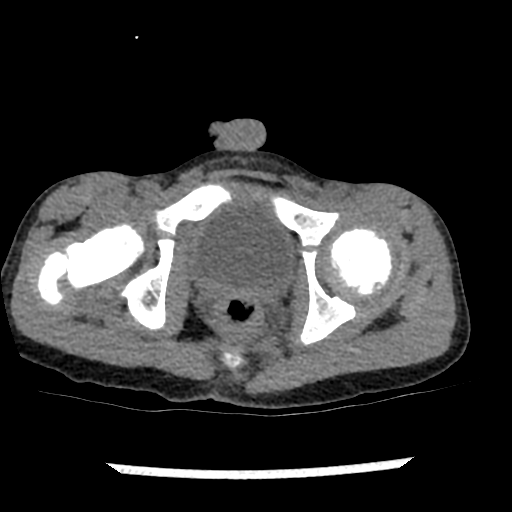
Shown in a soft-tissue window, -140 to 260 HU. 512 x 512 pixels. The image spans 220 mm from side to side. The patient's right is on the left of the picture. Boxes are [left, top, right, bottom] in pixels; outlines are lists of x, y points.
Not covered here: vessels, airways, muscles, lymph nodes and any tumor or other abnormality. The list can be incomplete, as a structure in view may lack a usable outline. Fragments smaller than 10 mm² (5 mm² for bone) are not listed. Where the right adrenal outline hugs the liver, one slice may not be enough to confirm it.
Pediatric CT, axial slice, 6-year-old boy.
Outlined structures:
The bladder is at outline 239,194 267,197 292,241 291,279 286,288 273,297 216,293 202,287 191,271 191,249 196,233 218,207; area 15.7 cm². The rectum is at [211, 297, 263, 348]; area 4.0 cm². The upper right femur is at outline 121,223 130,226 143,242 143,253 129,267 79,290 74,290 65,273 57,280 57,290 63,295 58,303 52,305 40,296 38,276 48,256 56,251 62,252 68,244 83,242 102,229; area 8.5 cm². Head of the left femur at outline 351,228 366,228 377,232 389,248 392,259 391,274 386,285 376,293 366,295 354,291 338,278 332,268 331,245 338,235; area 6.1 cm². Remaining bones at outline 162,239 169,239 174,243 165,292 165,321 161,327 152,329 140,323 132,315 127,298 122,295 122,292 133,279 154,268 159,263 160,248 158,241; outline 208,185 220,186 228,192 230,198 221,202 200,220 180,220 175,226 174,233 163,230 158,226 156,217 157,212 164,210 179,201 193,190; outline 278,197 289,200 311,210 336,213 338,216 329,231 321,238 318,244 303,245 300,235 295,230 286,226 278,217 273,201; outline 305,251 314,251 316,253 314,273 318,284 324,292 331,298 337,296 353,306 355,311 355,315 351,319 340,324 325,337 307,344 301,339 309,309 309,285 302,254. The body surface (skin) is at outline 230,120 254,122 276,152 316,174 349,182 398,186 424,200 439,215 455,249 469,314 467,342 450,366 426,381 393,391 311,407 250,409 212,402 180,403 140,391 82,383 35,363 20,350 1,306 4,299 0,268 1,258 34,201 54,184 79,174 121,172 138,175 177,166 198,154 214,129.